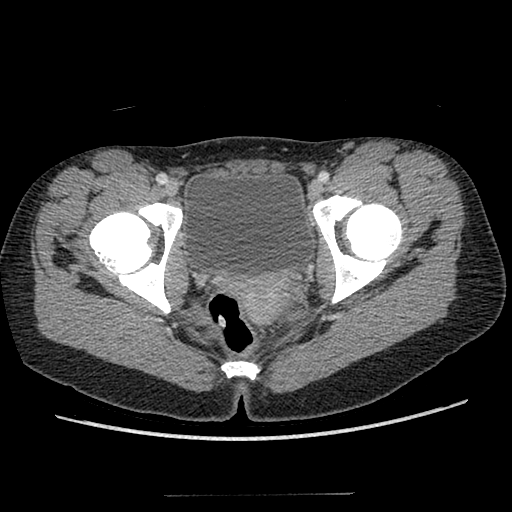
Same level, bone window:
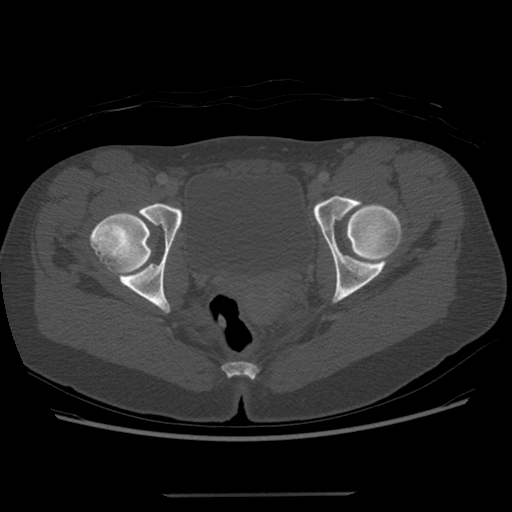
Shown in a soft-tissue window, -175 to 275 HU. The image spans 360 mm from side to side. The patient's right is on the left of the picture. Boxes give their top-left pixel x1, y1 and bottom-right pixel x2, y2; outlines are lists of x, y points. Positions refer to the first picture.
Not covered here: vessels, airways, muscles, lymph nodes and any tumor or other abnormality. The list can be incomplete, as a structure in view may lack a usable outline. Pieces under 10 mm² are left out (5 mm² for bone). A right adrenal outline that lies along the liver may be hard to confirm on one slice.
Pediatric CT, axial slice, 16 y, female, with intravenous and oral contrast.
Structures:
- Right proximal femur: outline [121, 212, 132, 214, 145, 224, 149, 231, 146, 243, 151, 253, 136, 269, 124, 273, 115, 273, 99, 260, 90, 244, 89, 236, 95, 226, 103, 219]
- Urinary bladder: outline [284, 174, 295, 177, 301, 185, 314, 234, 310, 263, 292, 273, 257, 278, 195, 269, 186, 257, 183, 243, 188, 181, 197, 175]
- Rectum: outline [217, 288, 233, 291, 239, 296, 249, 320, 257, 332, 259, 341, 254, 350, 244, 358, 232, 359, 225, 353, 208, 321, 205, 302, 211, 292]
- Uterus and cervix: x1=239 y1=281 x2=291 y2=324
- Left proximal femur: x1=347 y1=204 x2=401 y2=258
- Other bones: outline [157, 202, 176, 207, 181, 211, 181, 223, 165, 262, 163, 289, 169, 304, 169, 310, 166, 313, 123, 285, 118, 277, 120, 274, 136, 270, 146, 261, 157, 264, 161, 260, 164, 253, 163, 228, 149, 221, 146, 224, 136, 214, 142, 206]; x1=222 y1=362 x2=258 y2=378; outline [335, 195, 356, 198, 363, 204, 355, 211, 350, 210, 334, 223, 333, 234, 339, 250, 349, 256, 356, 254, 368, 259, 383, 258, 385, 265, 373, 279, 346, 297, 334, 302, 332, 300, 336, 288, 334, 263, 314, 217, 313, 209, 321, 200]
- Skin surface: outline [228, 136, 271, 136, 310, 143, 381, 136, 421, 142, 448, 154, 473, 182, 501, 256, 505, 298, 496, 320, 481, 335, 394, 393, 350, 411, 298, 421, 260, 422, 238, 413, 225, 421, 192, 423, 135, 413, 92, 399, 32, 370, 22, 358, 10, 326, 1, 295, 0, 271, 1, 241, 30, 186, 59, 162, 95, 148, 181, 146]